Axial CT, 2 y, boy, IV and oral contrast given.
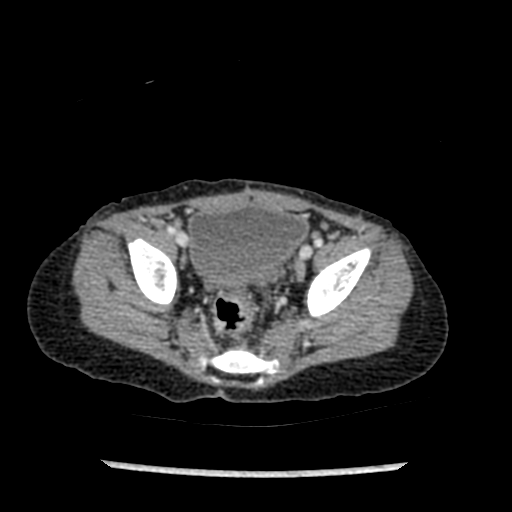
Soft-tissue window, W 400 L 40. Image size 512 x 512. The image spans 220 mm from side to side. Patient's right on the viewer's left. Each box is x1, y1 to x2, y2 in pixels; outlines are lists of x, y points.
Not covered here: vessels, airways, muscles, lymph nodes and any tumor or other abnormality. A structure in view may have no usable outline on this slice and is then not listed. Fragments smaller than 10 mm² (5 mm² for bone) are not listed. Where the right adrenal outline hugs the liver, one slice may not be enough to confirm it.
Structures:
The urinary bladder is at outline [249, 208, 303, 218, 307, 230, 279, 266, 262, 279, 240, 285, 218, 283, 205, 275, 192, 259, 190, 221, 198, 212, 219, 215]; 12.6 cm². Rectum at x1=211 y1=289 x2=257 y2=338; 3.6 cm². The bones are at x1=128 y1=238 x2=176 y2=304; x1=212 y1=350 x2=277 y2=373; outline [366, 248, 369, 250, 367, 263, 349, 293, 333, 309, 319, 316, 312, 315, 308, 308, 307, 298, 314, 279, 327, 266]. The skin surface is at outline [228, 178, 263, 180, 304, 188, 372, 212, 397, 228, 418, 254, 445, 303, 447, 336, 432, 366, 401, 387, 369, 395, 275, 403, 215, 399, 181, 402, 91, 377, 59, 363, 42, 350, 28, 320, 28, 293, 36, 271, 56, 246, 95, 212, 117, 200, 189, 180].